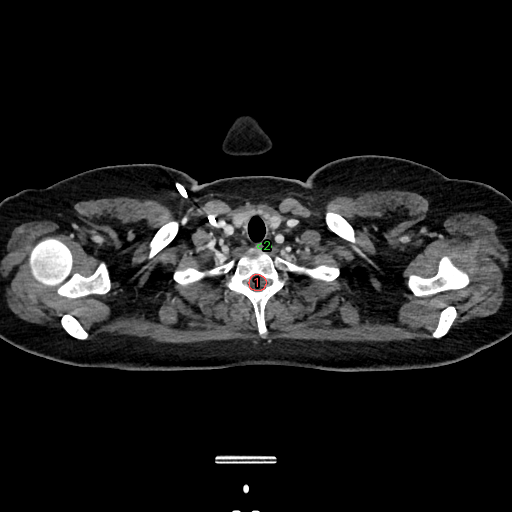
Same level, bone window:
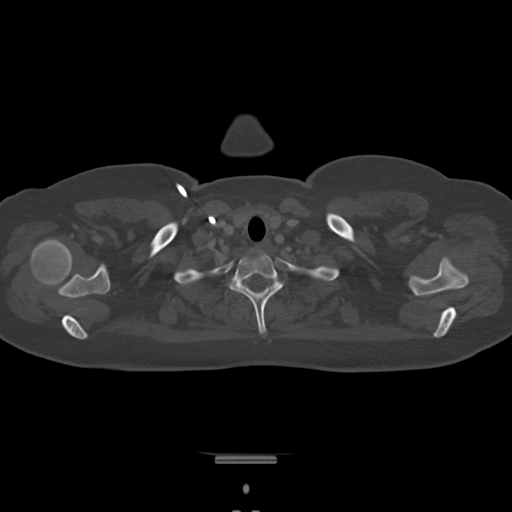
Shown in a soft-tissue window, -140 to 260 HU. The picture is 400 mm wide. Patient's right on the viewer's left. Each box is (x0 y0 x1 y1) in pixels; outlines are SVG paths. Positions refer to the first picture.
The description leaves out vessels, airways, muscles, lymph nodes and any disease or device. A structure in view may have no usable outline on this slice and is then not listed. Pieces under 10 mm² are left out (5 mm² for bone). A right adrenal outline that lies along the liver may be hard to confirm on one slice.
Axial CT, 16-year-old boy, with contrast.
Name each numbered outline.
1: spinal canal
2: esophagus
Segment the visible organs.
Spinal canal at outline M254 274H259L265 278L266 284L263 289L254 290L249 287V279Z. The esophagus is at (257 241 271 249). Skeleton at outline M46 240H56L60 242L69 250L71 254V267L69 272L61 281L55 284H47L38 279L34 274L31 263V255L33 250L40 243Z; outline M101 264L105 266L107 276L109 279V289L106 292H90L85 295L77 297H68L61 295L58 292V290L68 282L74 274L77 273L85 278H88L96 271Z; outline M67 314L78 322L87 334L86 337L82 339L75 337L64 328L61 320Z; outline M170 222H175L177 224L176 234L168 244L151 257L150 244L154 236L162 226Z; outline M188 268H192L201 272L203 275L198 279L185 284H181L174 279V275L177 271H184Z; (206 261 233 275); outline M262 254H266L270 258L277 273V279L282 282L283 285L270 296L266 302L264 307L265 331L260 333L254 306L250 299L246 295L231 289L228 285L238 267L239 261L242 258L255 259Z with a hole M253 273H260L267 278H271L273 283L261 292H253L242 283L243 279L248 278Z; outline M277 258L288 261L299 268H303L305 270H312L319 266H325L330 268H336L339 272L334 279L329 281L314 277L304 270H291L285 263L281 261L277 262Z; outline M330 212L341 216L351 226L354 237L353 241H350L338 235L330 229L326 221V216Z; outline M444 257H446L455 268L467 276L468 282L461 288H450L437 291L435 293L416 295L409 285L410 277L417 276L424 279L432 278L437 274L440 262Z; outline M450 306L455 309L456 316L447 331L443 335L435 337L433 333L438 326L440 315L446 308Z. Outer skin contour: outline M350 156H391L410 160L449 178L486 184L511 199L510 337L445 365L390 371H329L270 364L172 371L83 367L35 355L0 338L1 200L106 166L157 164L178 170L202 183L234 176H277L300 180L325 164Z; outline M244 118L252 120L266 135L269 144L264 151L254 155H235L226 150L224 146L226 136L232 126L236 122Z.